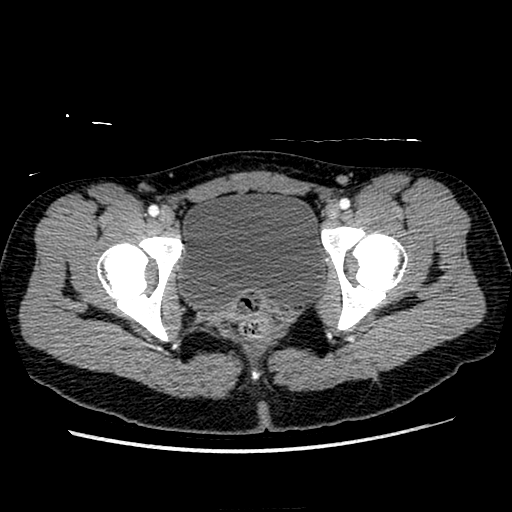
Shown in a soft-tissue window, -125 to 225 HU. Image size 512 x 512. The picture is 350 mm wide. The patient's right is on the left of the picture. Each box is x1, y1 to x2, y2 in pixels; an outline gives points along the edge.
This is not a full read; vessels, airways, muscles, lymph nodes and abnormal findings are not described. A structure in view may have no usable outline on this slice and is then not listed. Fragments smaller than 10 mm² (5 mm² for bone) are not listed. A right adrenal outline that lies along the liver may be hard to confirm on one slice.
Axial CT image, 15-year-old girl, IV contrast given.
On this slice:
Head of the right femur: outline [119, 245, 128, 245, 138, 249, 147, 260, 143, 269, 146, 283, 145, 287, 137, 295, 130, 298, 119, 298, 112, 295, 104, 287, 98, 276, 97, 265, 100, 258, 106, 251]; area 10.0 cm²
Bladder: outline [246, 194, 293, 198, 305, 203, 312, 211, 325, 273, 320, 292, 311, 300, 275, 304, 253, 287, 244, 289, 223, 307, 199, 307, 182, 297, 178, 275, 185, 251, 184, 220, 187, 213, 210, 200]; area 65.9 cm²
Uterus with cervix: outline [251, 289, 259, 291, 263, 296, 264, 306, 262, 309, 234, 322, 226, 322, 219, 318, 218, 314, 220, 311, 231, 305, 245, 291]; area 4.3 cm²
Rectum: outline [258, 314, 267, 316, 272, 321, 273, 324, 273, 327, 267, 339, 263, 343, 256, 343, 247, 339, 239, 332, 238, 329, 239, 324, 243, 320, 250, 316]; area 3.6 cm²
Head of the left femur: outline [373, 235, 392, 238, 403, 247, 407, 255, 405, 266, 398, 281, 387, 289, 380, 290, 366, 287, 357, 278, 360, 264, 354, 251, 362, 240]; area 10.7 cm²
Remaining bones: outline [154, 236, 176, 237, 182, 245, 180, 256, 172, 266, 166, 281, 160, 303, 160, 319, 166, 332, 166, 340, 160, 339, 124, 313, 117, 306, 116, 300, 118, 298, 130, 299, 142, 292, 148, 298, 157, 287, 159, 273, 156, 260, 139, 245, 143, 239]; outline [342, 226, 360, 228, 366, 236, 347, 249, 344, 254, 343, 273, 346, 279, 354, 288, 360, 284, 366, 288, 383, 290, 385, 292, 385, 297, 379, 303, 352, 326, 344, 330, 338, 327, 343, 303, 341, 286, 330, 254, 324, 247, 321, 239, 322, 230]
Body surface (skin): outline [239, 150, 282, 151, 347, 166, 427, 168, 444, 172, 465, 183, 484, 204, 510, 257, 510, 296, 491, 351, 405, 407, 376, 419, 312, 431, 248, 437, 149, 431, 73, 405, 37, 383, 20, 354, 1, 296, 1, 249, 22, 211, 43, 192, 66, 182, 149, 174, 206, 156]